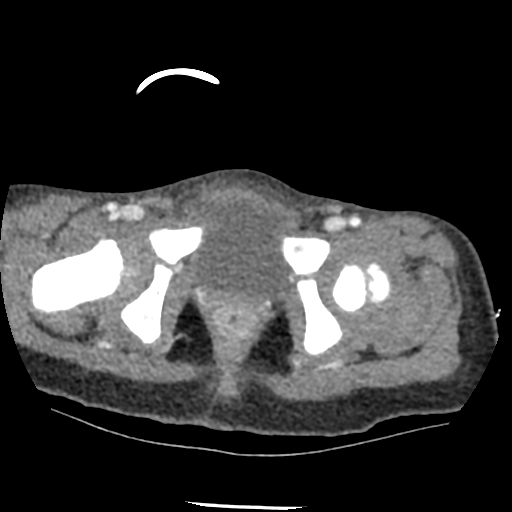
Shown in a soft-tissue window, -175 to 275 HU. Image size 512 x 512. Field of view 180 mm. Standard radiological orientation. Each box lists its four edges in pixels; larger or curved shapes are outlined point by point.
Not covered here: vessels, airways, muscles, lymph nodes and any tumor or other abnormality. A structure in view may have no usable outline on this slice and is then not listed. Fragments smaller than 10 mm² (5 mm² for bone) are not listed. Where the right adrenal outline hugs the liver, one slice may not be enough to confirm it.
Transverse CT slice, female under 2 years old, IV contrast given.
On this slice:
- Right proximal femur: outline (104, 239) (116, 242) (122, 261) (121, 275) (116, 288) (105, 296) (83, 301) (64, 311) (44, 312) (35, 308) (32, 302) (35, 273) (47, 264) (88, 252); 5.4 cm²
- Urinary bladder: outline (230, 200) (251, 202) (279, 222) (280, 253) (289, 275) (284, 287) (269, 299) (253, 300) (203, 291) (195, 285) (196, 261) (206, 234) (218, 207); 9.0 cm²
- Rectum: left=213, top=304, right=254, bottom=354; 2.0 cm²
- Left femoral head: left=333, top=262, right=389, bottom=311; 2.5 cm²
- Other bones: outline (156, 264) (161, 264) (169, 268) (172, 274) (162, 302) (160, 334) (151, 343) (145, 343) (126, 325) (121, 317) (121, 312) (129, 303) (135, 300) (149, 287) (154, 277) (154, 268); left=150, top=227, right=202, bottom=264; left=283, top=237, right=329, bottom=274; outline (309, 279) (315, 281) (321, 302) (335, 318) (342, 333) (337, 342) (317, 354) (309, 353) (303, 344) (306, 330) (306, 318) (297, 283) (300, 280)
- Skin surface: outline (224, 169) (260, 172) (312, 194) (363, 206) (425, 212) (457, 227) (472, 243) (481, 260) (496, 313) (496, 333) (491, 351) (467, 396) (446, 412) (396, 419) (350, 435) (282, 437) (130, 417) (81, 405) (43, 388) (29, 371) (1, 311) (1, 305) (5, 306) (0, 272) (0, 232) (4, 212) (1, 202) (12, 191) (27, 184) (128, 191)